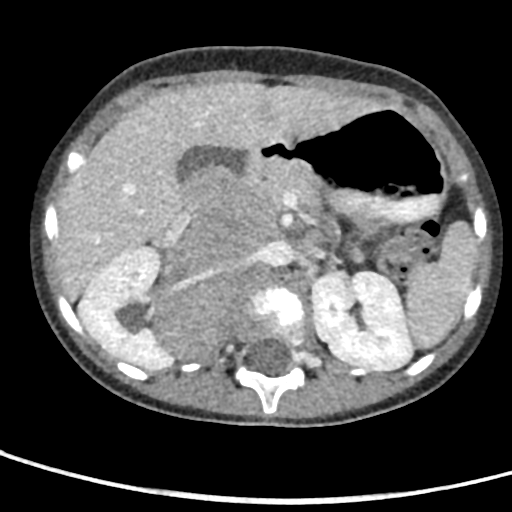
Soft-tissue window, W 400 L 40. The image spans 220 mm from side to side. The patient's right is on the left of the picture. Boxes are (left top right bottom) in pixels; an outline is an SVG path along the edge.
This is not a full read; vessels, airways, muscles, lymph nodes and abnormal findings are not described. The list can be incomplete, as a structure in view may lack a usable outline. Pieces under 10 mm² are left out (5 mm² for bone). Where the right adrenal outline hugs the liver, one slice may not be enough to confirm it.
Axial CT image, 6-year-old female, with contrast.
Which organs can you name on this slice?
Vertebral canal, liver, gallbladder, spleen, stomach, pancreas, duodenum, small bowel, large bowel, right kidney and left kidney.
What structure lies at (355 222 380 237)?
Small bowel.
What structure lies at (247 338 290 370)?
Vertebral canal.
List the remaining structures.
- Liver: outline M226 84L302 87L379 105L295 138L277 137L255 145L222 141L187 144L173 162V177L181 197L178 213L156 234L111 255L90 276L77 298L70 301L59 273L60 215L68 190L93 148L120 118L151 98L179 89Z
- Gallbladder: (175 143 248 180)
- Spleen: outline M459 220L470 227L476 241L477 258L472 284L451 330L434 345L419 348L414 342L408 321V286L423 265L435 263L439 259L448 228Z
- Stomach: outline M380 107H392L407 115L427 134L439 152L448 188L442 205L431 215L403 222L354 219L338 210L326 186L292 158L290 144L293 141Z
- Pancreas: outline M268 163L294 166L310 180L317 190L321 201V212L319 216L313 215L294 191L286 190L279 197L272 198L263 193L256 186L251 176L252 167L255 164Z; (347 246 364 262)
- Duodenum: (251 140 293 163)
- Large bowel: outline M433 217L441 225V238L437 252L424 261L404 285L399 284L378 270L376 259L378 251L385 241L401 230L408 227H416L421 221Z
- Right kidney: outline M137 246L152 248L159 255V269L147 294L142 299L124 302L115 311V317L130 333L143 328L151 331L173 360L169 366L161 369L144 367L111 354L90 335L78 315L79 302L97 272L119 253Z
- Left kidney: outline M364 271L387 278L401 301L412 353L402 366L393 370H370L344 361L332 352L315 328L312 287L316 279L334 274L349 285L357 272Z
- Bone: (45 207 57 238); (59 297 81 332); (68 152 83 170); (118 362 146 379); (186 365 196 369); outline M241 367L248 371L260 373L269 378L284 376L294 368H298L303 373V384L299 385L295 389L285 390L278 398L275 410L271 413H266L258 393L253 388L243 385L236 377V374Z; (254 288 303 327); (407 355 433 375); (464 287 480 317); (474 209 485 237)
- Body surface (skin): outline M214 45L297 47L392 68L432 91L475 146L493 184L502 218L504 261L501 289L491 323L476 349L448 380L429 394L393 411L335 426L274 428L195 421L140 407L112 393L74 361L54 334L35 292L28 241L32 197L46 159L85 105L123 70L166 52Z